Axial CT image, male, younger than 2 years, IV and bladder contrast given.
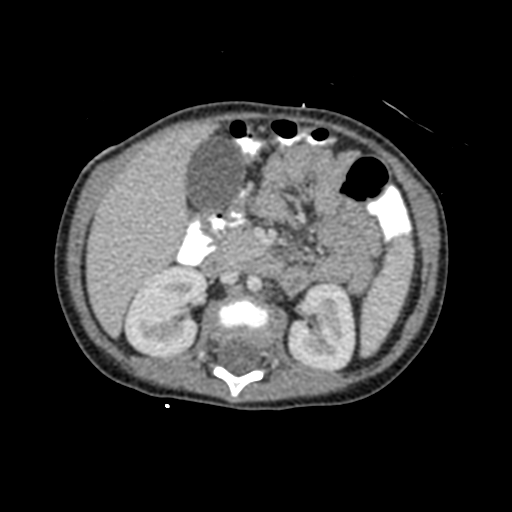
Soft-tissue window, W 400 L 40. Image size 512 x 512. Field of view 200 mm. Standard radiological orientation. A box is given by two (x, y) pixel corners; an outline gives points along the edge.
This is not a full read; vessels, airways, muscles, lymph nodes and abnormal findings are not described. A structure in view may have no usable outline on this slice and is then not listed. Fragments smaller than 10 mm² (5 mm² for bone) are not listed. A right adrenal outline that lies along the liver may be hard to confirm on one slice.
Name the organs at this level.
Liver, right kidney, large bowel, gallbladder, duodenum, vertebral canal, pancreas, small bowel, left kidney and spleen.
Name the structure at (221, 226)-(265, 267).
Pancreas.
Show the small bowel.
Outline (297, 144) (330, 148) (334, 154) (349, 149) (371, 152) (379, 156) (390, 170) (390, 180) (383, 190) (363, 205) (366, 214) (377, 224) (382, 250) (375, 274) (358, 296) (339, 283) (317, 281) (291, 298) (278, 283) (289, 266) (310, 267) (322, 255) (321, 222) (311, 182) (288, 187) (282, 194) (295, 214) (297, 223) (294, 227) (248, 212) (248, 197) (260, 185) (260, 173) (268, 155) (277, 146) (288, 148); area 19.4 cm².
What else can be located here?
- Liver: outline (203, 122) (219, 126) (202, 137) (187, 156) (183, 169) (187, 219) (177, 251) (167, 266) (138, 284) (125, 308) (119, 332) (112, 337) (94, 314) (85, 279) (86, 242) (98, 204) (112, 182) (145, 145) (184, 126); area 20.6 cm²
- Right kidney: outline (177, 265) (198, 269) (206, 282) (205, 302) (194, 305) (189, 311) (198, 326) (197, 335) (193, 344) (180, 355) (150, 357) (136, 351) (128, 343) (123, 327) (126, 314) (143, 281) (167, 267); area 8.9 cm²
- Large bowel: outline (250, 179) (255, 187) (246, 200) (245, 208) (249, 223) (241, 223) (228, 230) (219, 242) (219, 249) (211, 251) (198, 266) (188, 263) (175, 263) (174, 260) (186, 231) (189, 209) (192, 206) (210, 211) (225, 208); outline (276, 117) (325, 126) (335, 133) (337, 140) (329, 146) (317, 146) (300, 141) (287, 147) (276, 144) (259, 160) (248, 164) (241, 147) (225, 133) (227, 122) (232, 118) (244, 118) (255, 127); outline (392, 182) (398, 188) (403, 197) (411, 220) (414, 236) (412, 239) (407, 235) (394, 235) (386, 244) (384, 243) (376, 219) (366, 210) (366, 204) (380, 195); area 11.4 cm²
- Gallbladder: outline (210, 136) (225, 136) (231, 139) (240, 149) (245, 160) (245, 177) (241, 187) (232, 200) (219, 209) (197, 206) (188, 196) (185, 186) (188, 160) (194, 149); area 5.4 cm²
- Duodenum: outline (216, 251) (219, 252) (233, 268) (240, 268) (245, 266) (264, 254) (273, 254) (283, 262) (285, 265) (285, 269) (278, 277) (269, 277) (258, 273) (245, 271) (221, 271) (215, 277) (209, 277) (202, 272) (201, 266) (204, 260) (210, 254); area 2.0 cm²
- Vertebral canal: (218, 338)-(259, 374)
- Left kidney: outline (320, 283) (340, 286) (347, 293) (353, 312) (353, 353) (349, 361) (335, 371) (305, 365) (293, 358) (287, 347) (290, 324) (295, 319) (306, 322) (312, 319) (304, 304) (304, 293) (308, 288); area 7.0 cm²
- Spleen: outline (396, 236) (408, 237) (414, 247) (414, 267) (407, 296) (398, 318) (376, 352) (371, 357) (361, 358) (359, 352) (362, 298) (382, 267) (386, 249); area 6.0 cm²
- Bone: (213, 366)-(263, 396); (220, 301)-(267, 327)
- Body surface (skin): outline (222, 102) (321, 109) (355, 119) (390, 140) (426, 178) (440, 202) (446, 226) (448, 264) (436, 323) (413, 360) (393, 380) (366, 397) (323, 406) (246, 410) (155, 396) (130, 388) (104, 374) (85, 355) (67, 323) (55, 279) (55, 248) (65, 204) (80, 173) (102, 151) (161, 118) (188, 107)